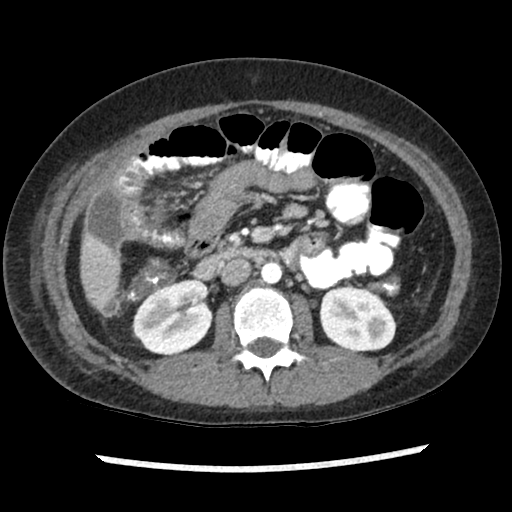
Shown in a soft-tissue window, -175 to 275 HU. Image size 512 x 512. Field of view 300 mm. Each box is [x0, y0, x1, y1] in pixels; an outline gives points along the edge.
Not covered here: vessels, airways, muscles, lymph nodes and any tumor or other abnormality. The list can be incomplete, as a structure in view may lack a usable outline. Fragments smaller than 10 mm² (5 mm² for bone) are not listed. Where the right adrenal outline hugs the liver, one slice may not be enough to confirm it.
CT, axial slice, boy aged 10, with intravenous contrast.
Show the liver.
At [79, 233, 121, 308].
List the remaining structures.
- Spinal canal: [252, 336, 276, 357]
- Duodenum: outline 243,246 255,246 273,249 279,254 280,261 257,263 247,257 237,256 226,261 219,275 213,280 203,280 194,277 193,267 200,259 215,252
- Small intestine: outline 232,111 252,112 266,123 290,117 329,132 352,132 363,137 374,149 377,159 377,172 368,185 368,210 364,219 355,225 344,226 332,218 323,203 328,188 320,184 304,193 258,193 235,210 213,250 197,257 183,255 182,245 159,249 128,239 124,234 123,200 113,180 118,170 140,148 168,130 198,121 213,122 216,116; outline 313,231 326,231 328,233 326,243 319,251 313,255 300,251 298,253 297,258 297,268 294,271 289,270 283,261 281,250 297,236
- Large intestine: outline 151,255 159,256 170,262 177,270 179,275 178,279 154,290 137,302 129,301 125,296 126,287 140,264; outline 385,174 412,180 422,192 426,204 424,220 413,235 400,243 395,255 391,271 397,272 401,278 399,293 388,297 371,290 366,284 376,278 368,273 344,279 324,290 313,288 300,269 300,253 314,256 330,246 336,258 341,244 363,240 370,210 370,184 374,178
- Right kidney: outline 185,280 200,281 207,288 204,302 211,312 211,323 203,337 192,347 173,354 155,353 145,347 134,332 133,319 136,311 151,294
- Left kidney: outline 344,286 356,287 372,293 389,311 395,323 395,330 391,341 385,347 366,351 348,349 334,342 325,333 320,321 322,298 328,291
- Bones: outline 254,288 270,289 288,303 292,320 288,345 291,351 303,357 299,361 294,359 288,366 275,365 268,379 259,367 252,366 246,369 243,363 235,358 244,350 261,358 268,358 278,352 282,346 278,340 265,335 253,339 244,346 240,341 234,327 235,308 240,299
- Skin surface: outline 238,57 314,62 387,86 430,115 452,137 476,170 491,202 499,232 501,280 497,304 491,323 473,354 451,378 424,397 386,411 336,423 268,427 184,425 115,411 75,395 41,366 21,338 1,288 1,238 16,197 44,151 88,107 131,82 183,64